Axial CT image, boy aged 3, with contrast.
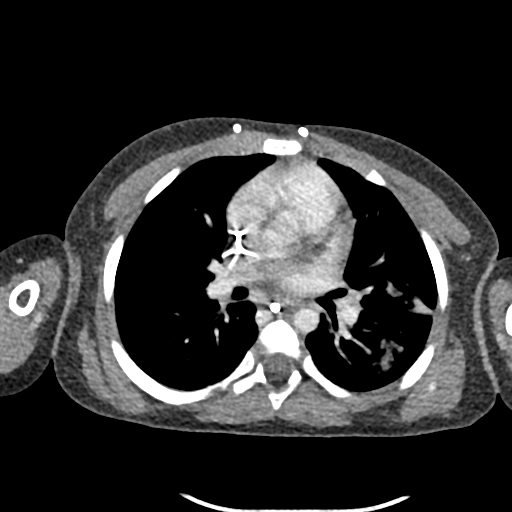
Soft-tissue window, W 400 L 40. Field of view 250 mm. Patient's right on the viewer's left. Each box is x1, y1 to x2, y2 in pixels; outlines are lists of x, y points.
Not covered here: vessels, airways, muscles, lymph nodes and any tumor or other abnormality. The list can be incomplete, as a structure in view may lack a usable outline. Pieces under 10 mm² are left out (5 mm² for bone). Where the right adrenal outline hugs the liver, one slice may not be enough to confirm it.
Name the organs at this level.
Vertebral canal, right lung, left lung, heart and esophagus.
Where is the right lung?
Outline [253, 154, 267, 154, 273, 159, 238, 185, 225, 204, 227, 237, 219, 257, 211, 256, 205, 266, 212, 278, 203, 289, 207, 298, 218, 304, 210, 324, 217, 346, 220, 330, 214, 323, 222, 316, 223, 322, 228, 324, 228, 306, 237, 302, 248, 302, 254, 307, 257, 335, 239, 362, 218, 381, 196, 389, 167, 385, 147, 373, 132, 358, 120, 335, 114, 290, 124, 245, 144, 209, 191, 166, 210, 158] with a hole [203, 211, 214, 222, 212, 230, 203, 219]; x1=232 y1=288 x2=247 y2=299.
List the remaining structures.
- Vertebral canal: x1=264 y1=355 x2=290 y2=381
- Left lung: outline [322, 159, 350, 168, 394, 196, 423, 243, 435, 279, 433, 307, 417, 295, 410, 300, 411, 312, 431, 318, 421, 351, 400, 376, 365, 391, 347, 389, 330, 380, 317, 367, 306, 346, 307, 336, 317, 329, 323, 318, 330, 324, 336, 323, 336, 328, 331, 331, 337, 347, 342, 338, 354, 342, 367, 354, 372, 352, 352, 334, 363, 310, 362, 299, 373, 289, 372, 285, 359, 289, 353, 287, 346, 275, 357, 220, 343, 192, 320, 164] with a hole [388, 281, 403, 293, 400, 297, 393, 298, 385, 292] with a hole [383, 338, 392, 339, 403, 347, 387, 370, 377, 363, 383, 352, 379, 347]
- Heart: outline [287, 160, 302, 160, 320, 168, 340, 191, 352, 219, 351, 244, 342, 269, 329, 283, 306, 293, 272, 290, 250, 280, 236, 265, 229, 241, 228, 209, 234, 195, 262, 171]
- Esophagus: x1=259 y1=294 x2=294 y2=318
- Bone: x1=9 y1=280 x2=39 y2=315; outline [119, 238, 121, 238, 122, 240, 121, 251, 115, 269, 111, 294, 107, 297, 104, 293, 104, 267, 106, 257, 114, 242]; outline [114, 343, 117, 343, 128, 357, 145, 374, 165, 388, 177, 392, 195, 392, 206, 389, 208, 390, 206, 395, 198, 400, 187, 403, 169, 403, 151, 395, 137, 385, 123, 370, 113, 351, 112, 345]; outline [172, 170, 177, 170, 177, 174, 173, 179, 149, 201, 146, 201, 146, 197, 154, 185]; outline [249, 353, 253, 357, 253, 366, 250, 370, 239, 378, 242, 379, 249, 376, 258, 366, 260, 366, 265, 378, 264, 381, 256, 381, 248, 388, 239, 393, 236, 392, 234, 389, 234, 384, 236, 382, 235, 380, 232, 380, 223, 386, 221, 384, 236, 370, 246, 355]; x1=260 y1=320 x2=299 y2=356; x1=264 y1=139 x2=300 y2=154; outline [295, 371, 300, 376, 299, 380, 286, 395, 279, 406, 274, 407, 270, 399, 270, 395, 286, 391, 289, 387, 289, 379, 292, 373]; outline [306, 358, 309, 358, 311, 360, 314, 367, 323, 377, 335, 386, 342, 389, 346, 393, 346, 395, 342, 397, 334, 395, 311, 376, 304, 367, 304, 361]; x1=368 y1=171 x2=383 y2=184; outline [429, 347, 433, 349, 433, 353, 427, 367, 418, 379, 411, 385, 403, 387, 402, 381, 404, 376, 422, 353]; outline [424, 234, 428, 235, 433, 241, 443, 263, 447, 281, 447, 297, 444, 305, 440, 303, 436, 276, 424, 242]; x1=506 y1=306 x2=511 y2=334
- Body surface (skin): outline [212, 116, 364, 130, 408, 146, 446, 172, 481, 209, 501, 248, 511, 257, 510, 406, 498, 397, 493, 406, 472, 423, 420, 435, 268, 437, 175, 431, 101, 415, 77, 403, 60, 386, 51, 363, 38, 380, 24, 389, 1, 395, 1, 248, 30, 236, 60, 229, 92, 179, 111, 158, 137, 138, 174, 122]